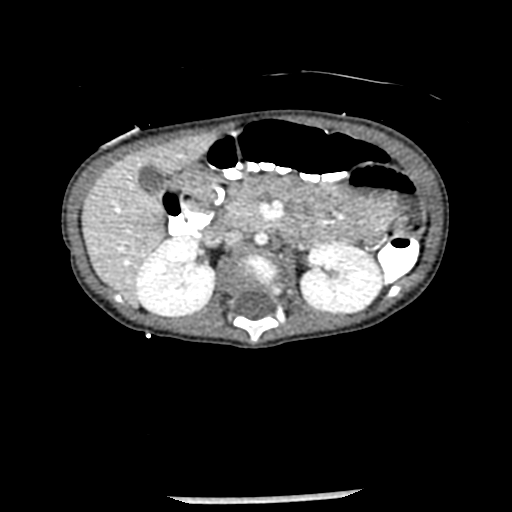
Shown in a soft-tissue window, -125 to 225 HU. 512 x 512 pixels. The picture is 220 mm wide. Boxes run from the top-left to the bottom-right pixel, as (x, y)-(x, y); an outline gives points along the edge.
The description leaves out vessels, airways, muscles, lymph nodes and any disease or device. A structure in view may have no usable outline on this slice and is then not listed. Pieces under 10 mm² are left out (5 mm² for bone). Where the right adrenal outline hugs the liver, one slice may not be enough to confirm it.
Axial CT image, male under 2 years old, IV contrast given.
Structures:
- Liver: outline (210, 131) (217, 133) (174, 172) (165, 173) (150, 161) (144, 161) (135, 171) (140, 191) (160, 206) (163, 231) (135, 270) (133, 290) (137, 307) (132, 307) (92, 266) (82, 230) (84, 200) (96, 179) (121, 158) (151, 145)
- Right kidney: outline (178, 235) (190, 235) (199, 241) (196, 260) (214, 270) (213, 291) (207, 304) (199, 311) (183, 316) (161, 316) (139, 303) (135, 277) (140, 264) (150, 252) (164, 240)
- Gallbladder: (137, 163)-(165, 196)
- Large intestine: (160, 182)-(225, 238); outline (264, 117) (286, 118) (352, 134) (383, 146) (393, 154) (393, 158) (388, 165) (379, 162) (358, 164) (342, 180) (329, 183) (305, 181) (269, 171) (246, 173) (240, 179) (230, 180) (206, 165) (201, 153) (212, 141) (251, 120); outline (394, 228) (406, 230) (414, 234) (419, 240) (420, 249) (417, 261) (411, 270) (397, 280) (384, 285) (384, 272) (382, 267) (376, 256) (365, 246) (378, 244) (384, 233) (387, 230)
- Small intestine: outline (195, 160) (228, 182) (238, 182) (249, 174) (268, 173) (326, 185) (343, 182) (362, 164) (397, 167) (408, 172) (420, 190) (427, 216) (426, 230) (420, 237) (405, 227) (392, 226) (387, 227) (375, 243) (360, 245) (341, 239) (319, 239) (313, 243) (311, 221) (305, 216) (289, 213) (281, 199) (271, 196) (263, 196) (259, 200) (254, 216) (218, 217) (227, 199) (227, 190) (219, 181) (215, 180) (201, 192) (168, 185) (174, 174)
- Duodenum: outline (260, 218) (305, 219) (311, 228) (309, 246) (306, 249) (298, 249) (282, 241) (275, 235) (264, 231) (230, 230) (224, 235) (221, 242) (214, 246) (210, 246) (204, 241) (207, 230) (217, 221)
- Spinal canal: (234, 290)-(271, 318)
- Left kidney: outline (323, 241) (338, 241) (357, 246) (377, 263) (382, 275) (382, 286) (377, 296) (362, 310) (347, 314) (337, 313) (312, 307) (304, 299) (299, 284) (302, 275) (311, 267) (308, 252) (314, 244)
- Skeleton: (115, 294)-(121, 301); outline (280, 308) (283, 313) (284, 320) (282, 322) (279, 322) (274, 327) (265, 329) (255, 340) (252, 339) (250, 333) (246, 329) (235, 325) (233, 322) (238, 316) (244, 317) (252, 321) (257, 321) (265, 317) (270, 317) (274, 319) (276, 317) (277, 310); (248, 257)-(273, 278); (389, 286)-(399, 295)
- Outer skin contour: outline (268, 108) (318, 109) (323, 114) (376, 122) (406, 136) (427, 155) (439, 173) (449, 208) (445, 248) (427, 286) (402, 309) (363, 329) (271, 347) (234, 347) (160, 337) (128, 327) (111, 317) (78, 282) (62, 233) (62, 204) (76, 170) (103, 144) (131, 130)